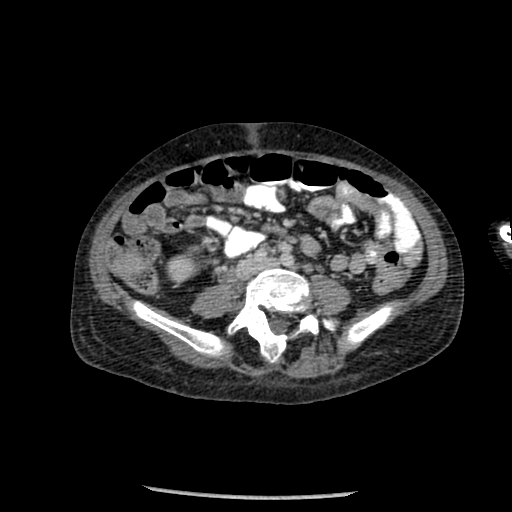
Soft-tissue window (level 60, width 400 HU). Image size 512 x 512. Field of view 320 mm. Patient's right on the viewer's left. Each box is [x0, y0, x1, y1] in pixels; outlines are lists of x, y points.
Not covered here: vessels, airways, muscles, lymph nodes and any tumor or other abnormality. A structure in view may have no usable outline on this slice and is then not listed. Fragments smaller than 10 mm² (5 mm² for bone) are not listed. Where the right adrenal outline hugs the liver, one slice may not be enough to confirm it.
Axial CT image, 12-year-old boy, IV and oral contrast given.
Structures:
| Structure | Location |
|---|---|
| Small intestine | outline 265,152 351,166 385,184 417,222 423,241 420,263 410,267 404,256 388,248 358,275 332,271 330,262 335,255 360,253 375,233 372,217 358,208 355,210 357,222 336,231 307,211 308,204 314,199 330,196 335,191 332,187 316,192 289,187 285,192 287,208 279,213 214,200 201,183 188,187 182,204 168,208 165,211 167,215 178,221 193,213 214,216 267,235 254,249 236,257 225,257 222,238 207,229 170,236 150,227 139,234 124,231 121,221 124,210 152,180 208,160; [298, 232, 321, 257] |
| Large intestine | outline 114,231 120,232 127,238 148,236 158,240 160,250 155,262 158,276 158,290 156,293 150,295 138,292 108,271 105,262 105,250 108,239; [184, 191, 207, 204]; [372, 251, 415, 293] |
| Right kidney | [165, 254, 200, 283] |
| Bones | outline 136,302 139,302 165,318 195,330 215,336 219,340 222,347 215,353 207,353 195,349 176,335 140,317 134,309 134,304; outline 276,268 300,276 307,284 308,294 303,294 296,302 304,306 302,311 278,310 272,305 268,308 259,304 257,307 264,313 270,330 274,335 293,333 299,329 302,319 312,315 317,320 317,332 313,333 305,329 295,337 286,339 283,350 271,361 262,353 259,342 250,335 246,326 236,329 232,334 228,328 245,305 248,285 261,272; [324, 320, 332, 329]; outline 384,307 389,307 391,309 385,320 379,326 359,341 352,342 348,339 349,331 355,324; [499, 225, 510, 242] |
| Skin surface | outline 223,122 297,122 333,130 388,160 432,199 453,230 463,266 461,318 455,335 441,352 413,369 359,391 294,405 185,397 98,369 78,355 70,333 72,281 78,244 92,214 112,187 144,156 185,132; [490, 221, 511, 269] |